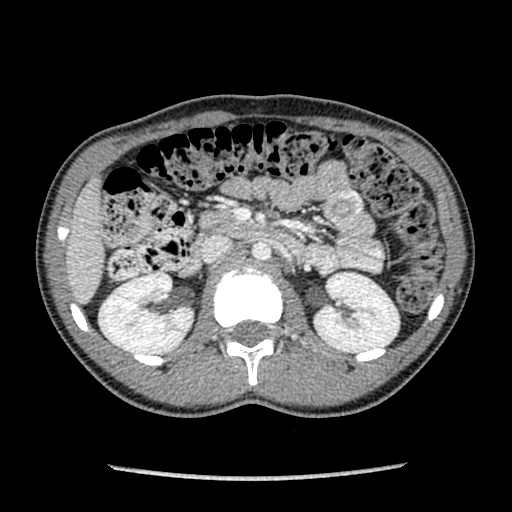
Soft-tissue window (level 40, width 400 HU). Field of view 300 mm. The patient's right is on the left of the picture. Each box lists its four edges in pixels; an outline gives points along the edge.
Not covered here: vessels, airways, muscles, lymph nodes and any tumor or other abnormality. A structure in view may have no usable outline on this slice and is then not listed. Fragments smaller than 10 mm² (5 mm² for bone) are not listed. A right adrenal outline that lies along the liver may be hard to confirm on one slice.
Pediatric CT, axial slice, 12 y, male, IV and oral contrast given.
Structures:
- Vertebral canal: left=234, top=320, right=268, bottom=346
- Liver: outline (100, 176) (102, 177) (100, 236) (105, 256) (104, 267) (99, 285) (91, 300) (87, 304) (82, 304) (76, 300) (70, 287) (65, 257) (66, 244) (77, 198) (82, 188) (91, 179)
- Pancreas: left=198, top=209, right=230, bottom=230
- Duodenum: outline (201, 232) (204, 234) (198, 249) (202, 263) (201, 266) (195, 273) (185, 277) (181, 277) (178, 274) (178, 272) (190, 262) (193, 252) (193, 243) (198, 234); left=214, top=223, right=282, bottom=239
- Small bowel: outline (330, 158) (346, 163) (347, 183) (360, 194) (365, 210) (375, 222) (372, 236) (381, 241) (384, 250) (380, 274) (339, 268) (322, 277) (313, 265) (296, 262) (282, 241) (285, 233) (305, 244) (336, 243) (336, 231) (322, 210) (322, 200) (313, 201) (298, 210) (282, 211) (266, 197) (241, 199) (219, 191) (220, 184) (234, 176) (249, 179) (266, 176) (285, 182) (310, 180) (316, 176) (319, 163)
- Large bowel: outline (126, 165) (187, 207) (193, 215) (197, 227) (190, 259) (177, 271) (152, 271) (122, 281) (111, 280) (106, 274) (107, 260) (114, 251) (106, 248) (102, 241) (102, 183) (110, 170); outline (272, 119) (301, 132) (351, 133) (373, 140) (389, 150) (422, 186) (423, 197) (435, 212) (433, 225) (437, 229) (437, 241) (445, 250) (433, 296) (419, 314) (402, 311) (395, 298) (398, 284) (411, 271) (410, 252) (396, 230) (398, 217) (381, 218) (371, 212) (370, 203) (348, 181) (351, 167) (343, 150) (326, 153) (316, 165) (315, 174) (309, 178) (283, 179) (247, 170) (200, 192) (144, 173) (133, 158) (142, 144) (194, 126) (211, 127)
- Right kidney: outline (157, 272) (170, 276) (171, 291) (156, 296) (145, 307) (154, 313) (164, 314) (179, 306) (189, 306) (194, 310) (193, 323) (181, 343) (167, 354) (131, 353) (105, 337) (98, 324) (98, 311) (103, 300) (117, 286)
- Left kidney: outline (344, 271) (367, 277) (394, 304) (400, 325) (396, 336) (387, 345) (367, 351) (345, 352) (327, 344) (316, 331) (313, 317) (322, 308) (331, 306) (342, 313) (355, 309) (334, 299) (326, 289) (326, 281) (332, 275)
- Bone: left=58, top=227, right=68, bottom=239; left=71, top=304, right=87, bottom=330; left=134, top=354, right=163, bottom=365; outline (247, 268) (259, 272) (260, 276) (266, 274) (275, 285) (281, 298) (280, 316) (276, 321) (270, 323) (244, 319) (232, 326) (224, 327) (214, 315) (214, 296) (217, 285) (224, 274) (236, 270) (235, 275) (243, 275) (248, 272); outline (265, 339) (270, 339) (272, 341) (273, 351) (269, 355) (264, 355) (260, 358) (257, 365) (256, 383) (252, 385) (248, 381) (248, 370) (246, 361) (240, 356) (230, 356) (227, 352) (227, 345) (228, 342) (237, 342) (246, 347) (251, 348); left=356, top=348, right=384, bottom=361; left=428, top=295, right=443, bottom=319
- Body surface (skin): outline (216, 94) (296, 94) (336, 100) (369, 110) (404, 124) (421, 135) (436, 149) (454, 175) (473, 230) (475, 259) (469, 291) (455, 324) (442, 344) (413, 377) (379, 404) (351, 415) (326, 419) (297, 417) (260, 405) (244, 405) (204, 417) (157, 415) (125, 402) (103, 386) (75, 357) (54, 327) (40, 293) (35, 248) (44, 200) (61, 165) (77, 146) (101, 130) (185, 100)